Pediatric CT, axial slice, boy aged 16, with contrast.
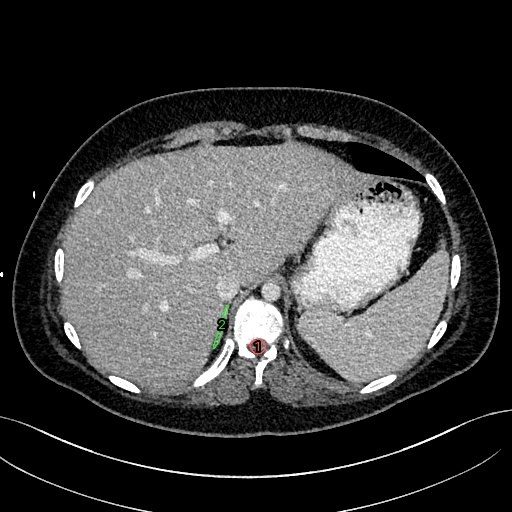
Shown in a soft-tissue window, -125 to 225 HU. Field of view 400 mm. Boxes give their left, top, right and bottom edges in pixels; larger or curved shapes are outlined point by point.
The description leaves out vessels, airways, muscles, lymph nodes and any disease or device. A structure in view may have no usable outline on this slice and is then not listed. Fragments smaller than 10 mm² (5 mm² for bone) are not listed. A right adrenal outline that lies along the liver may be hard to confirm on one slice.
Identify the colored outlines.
1: spinal canal
2: right adrenal gland
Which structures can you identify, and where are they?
Liver: outline (292, 140) (331, 154) (372, 176) (327, 210) (301, 251) (290, 255) (264, 277) (237, 289) (233, 299) (223, 307) (207, 358) (194, 379) (177, 386) (154, 386) (122, 377) (102, 365) (76, 332) (65, 295) (70, 235) (98, 184) (122, 166) (148, 156) (197, 146) (264, 148)
Right adrenal gland: outline (227, 305) (228, 307) (223, 329) (217, 344) (213, 348) (213, 344) (222, 316)
Spinal canal: outline (257, 339) (260, 339) (265, 343) (265, 349) (261, 353) (257, 354) (254, 353) (249, 346) (252, 341)
Stomach: outline (374, 178) (399, 182) (413, 194) (421, 208) (422, 223) (406, 270) (393, 285) (355, 311) (341, 314) (301, 309) (290, 288) (292, 270) (308, 257) (323, 232) (331, 209)
Spleen: outline (442, 238) (446, 242) (449, 265) (441, 310) (421, 350) (400, 367) (368, 381) (352, 381) (332, 367) (298, 331) (297, 323) (303, 312) (322, 312) (345, 319) (359, 315) (409, 281) (438, 250) (438, 242)
Left lung: outline (351, 142) (370, 146) (397, 159) (413, 169) (421, 178) (410, 179) (408, 177) (382, 175) (379, 173) (371, 173) (358, 169) (354, 164) (352, 154) (348, 146)
Bones: outline (59, 250) (61, 250) (63, 253) (63, 274) (59, 280) (56, 277) (56, 271) (54, 267) (54, 259) (56, 253); outline (66, 323) (69, 323) (73, 327) (79, 341) (78, 346) (76, 346) (66, 334) (64, 330) (64, 325); outline (89, 182) (93, 185) (90, 192) (80, 204) (76, 205) (76, 198) (80, 189); outline (111, 376) (115, 376) (130, 382) (137, 388) (137, 391) (130, 391) (113, 383) (110, 379); outline (227, 340) (231, 340) (233, 342) (233, 347) (229, 355) (229, 358) (222, 370) (216, 376) (202, 385) (196, 385) (196, 380) (204, 372) (208, 370) (220, 356); outline (247, 300) (258, 300) (264, 304) (269, 304) (278, 311) (281, 317) (281, 323) (278, 326) (280, 331) (271, 343) (261, 337) (252, 338) (248, 342) (246, 347) (252, 353) (252, 357) (246, 357) (239, 353) (238, 343) (234, 333) (236, 314) (239, 308); outline (272, 346) (275, 348) (276, 351) (275, 356) (266, 363) (261, 374) (261, 381) (257, 383) (256, 366) (265, 358) (266, 352); outline (391, 374) (395, 378) (390, 383) (366, 393) (362, 392) (362, 390) (374, 380); outline (428, 175) (432, 176) (439, 185) (443, 195) (443, 200) (441, 200) (436, 195) (428, 183) (426, 178); outline (441, 322) (445, 323) (444, 332) (433, 345) (429, 346) (428, 345) (434, 330); outline (455, 256) (457, 256) (459, 259) (459, 276) (457, 282) (453, 286) (450, 280) (450, 275) (452, 269) (452, 260)
Skin surface: outline (204, 88) (320, 88) (364, 96) (412, 118) (449, 153) (481, 207) (499, 268) (499, 310) (495, 328) (483, 354) (466, 371) (374, 417) (326, 431) (302, 435) (200, 437) (127, 421) (49, 379) (30, 362) (14, 324) (12, 284) (24, 239) (56, 177) (72, 155) (101, 126) (121, 112) (153, 98)